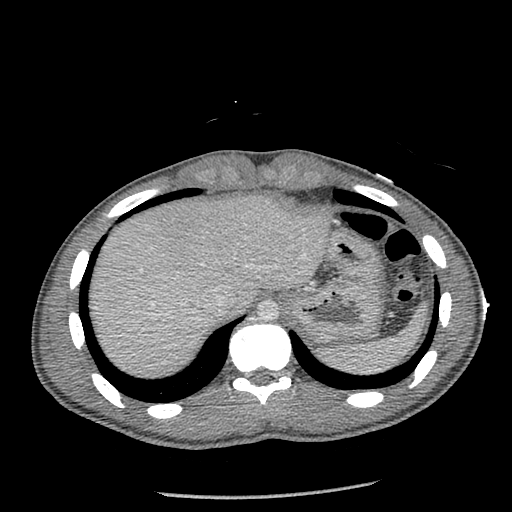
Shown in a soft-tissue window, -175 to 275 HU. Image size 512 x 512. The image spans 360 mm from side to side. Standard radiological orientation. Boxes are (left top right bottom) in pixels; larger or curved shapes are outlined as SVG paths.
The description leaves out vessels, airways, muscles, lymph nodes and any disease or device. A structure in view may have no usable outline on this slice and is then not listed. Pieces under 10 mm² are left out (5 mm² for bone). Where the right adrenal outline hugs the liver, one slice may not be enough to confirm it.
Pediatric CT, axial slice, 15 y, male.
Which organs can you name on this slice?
Right lung, liver, vertebral canal, esophagus, heart, stomach, left lung, spleen and large bowel.
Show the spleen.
Outline M426 301L428 309L421 334L407 354L393 365L368 371L345 369L324 361L314 351L317 347L365 343L391 336L405 327L416 307Z.
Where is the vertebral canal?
At (250 369 272 384).
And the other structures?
Right lung: outline M94 254L87 285V315L95 341L108 362L120 372L139 380L170 378L184 371L198 357L206 341L219 328L232 323L225 360L208 382L192 393L172 401H145L122 392L102 374L86 342L80 318V285Z; outline M187 188H195L197 192L193 195H184L182 197H177L174 199H170L168 201H163L154 205H150L145 208H138L140 205L153 198L163 196L171 192L185 190Z
Liver: outline M236 193L264 194L291 211L328 209L331 219L315 271L297 287H257L247 308L216 327L193 359L170 375L141 377L115 366L100 347L89 316L94 266L108 235L129 217L164 202Z
Esophagus: (258 287 281 300)
Heart: (279 189 317 210)
Stomach: outline M338 228L363 237L381 255L382 322L376 333L363 339L322 344L304 331L290 309L288 298L296 292L312 290L338 278V270L327 249L329 235Z
Left lung: outline M432 327V337L429 346L412 370L404 377L394 383L380 387H356L353 389L334 387L313 377L296 358L290 337L292 333L295 334L309 353L320 364L336 372L351 376H376L378 374L387 373L408 362L420 349Z; outline M336 190H344L347 192L360 194L374 202H378L386 206L393 212V214H388L371 207H363L361 205H353L351 203H341L334 196V192Z
Large bowel: outline M345 210L366 211L380 215L409 230L416 237L421 245L422 255L418 261L421 271V286L415 300L403 304L392 299L390 293L394 274L392 264L376 243L340 222L338 213Z
Bone: (68 313 83 347); (70 251 88 287); outline M94 374H98L115 388L119 394V399L122 404L121 407L113 404L98 390L92 379V376Z; outline M146 190H154V193L144 201L123 213L114 216L109 215L112 208L118 202L128 196Z; (148 404 181 418); (230 326 290 371); outline M282 377H287L290 380V385L285 389L274 390L268 396L264 403H261L253 394L246 391L238 390L234 387V381L237 378H244L255 386H267L273 382H277Z; (348 392 382 407); outline M357 186H367L380 190L391 196L394 199L395 203L393 205L381 203L359 192L356 189Z; outline M428 352H434L436 354L435 361L425 376L416 385L411 386L414 380V373L416 367Z; outline M425 236H431L442 249L445 257V265L443 267L438 265L426 251L422 242Z; (439 293 451 325)
Body surface (skin): outline M286 149L306 150L335 158L387 178L433 211L462 243L479 277L487 307L479 344L456 381L423 410L378 431L336 441L265 439L209 449H175L145 443L82 417L59 403L43 386L34 368L32 320L46 272L74 227L97 204L122 186L182 160L220 150L261 152Z